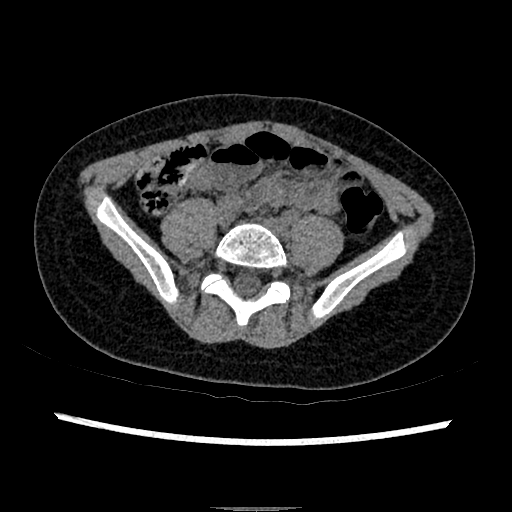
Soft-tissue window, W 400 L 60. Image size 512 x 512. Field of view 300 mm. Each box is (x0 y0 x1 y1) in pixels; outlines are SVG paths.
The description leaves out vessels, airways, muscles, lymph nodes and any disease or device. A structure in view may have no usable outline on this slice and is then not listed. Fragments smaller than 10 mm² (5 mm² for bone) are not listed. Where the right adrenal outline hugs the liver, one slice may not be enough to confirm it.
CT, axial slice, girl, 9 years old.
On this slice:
| Structure | Location |
|---|---|
| Small bowel | outline M262 129L292 143L341 158L362 174L363 181L341 189L338 210L332 214L294 205L265 203L244 211L218 204L222 194L245 190L260 178V174L246 183L219 191H192L187 188L190 174L216 148L238 142Z; area 32.1 cm² |
| Large bowel | outline M198 141L206 146L207 155L188 174L180 197L162 215L146 213L140 205L139 194L134 182L136 172L154 156Z; (340 185 383 236); area 16.6 cm² |
| Bone | outline M105 197L109 199L127 225L167 263L177 290L174 301L169 302L160 294L150 273L132 247L117 232L98 218L97 210Z; outline M210 274H218L221 276L232 292L242 301L254 302L258 300L267 292L273 282L284 283L289 288V297L284 302L272 303L255 311L249 316L244 325H240L237 322L234 309L224 299L216 293L206 292L201 288L202 282Z; (216 224 285 267); outline M400 232L402 234L405 252L400 257L362 278L329 312L321 317H316L313 312V306L329 283L343 273L371 258Z |
| Body surface (skin) | outline M224 93L302 97L343 108L396 137L446 180L467 217L475 262L465 307L450 332L432 350L398 371L356 387L331 391L261 388L200 381L120 361L89 345L61 319L42 285L34 250L36 205L56 163L78 141L121 118L184 98Z |